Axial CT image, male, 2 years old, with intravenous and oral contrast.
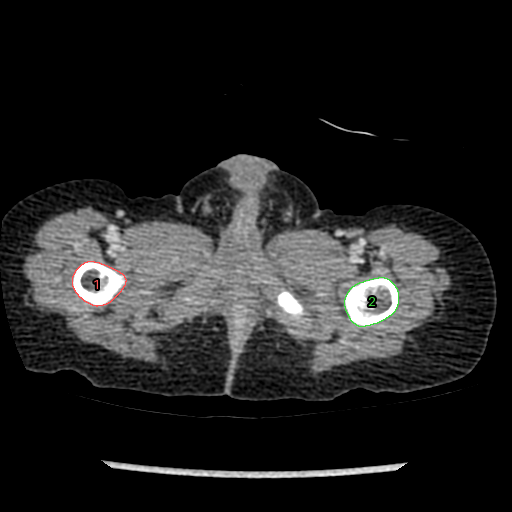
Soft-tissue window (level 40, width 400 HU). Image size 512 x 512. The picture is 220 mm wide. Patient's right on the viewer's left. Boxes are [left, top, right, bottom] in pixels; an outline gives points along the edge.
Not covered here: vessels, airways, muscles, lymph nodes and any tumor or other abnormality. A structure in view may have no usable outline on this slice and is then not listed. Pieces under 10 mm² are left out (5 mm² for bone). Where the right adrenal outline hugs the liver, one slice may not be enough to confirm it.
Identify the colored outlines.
1: right proximal femur
2: left proximal femur
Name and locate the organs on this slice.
Right proximal femur: [72, 261, 126, 306]
Left proximal femur: [344, 277, 398, 326]
Other bones: [278, 292, 301, 314]
Outer skin contour: outline 241,155 272,162 300,180 324,205 338,212 355,213 394,204 414,205 443,213 467,228 487,255 496,291 491,330 474,367 451,383 422,391 357,391 326,401 245,401 209,396 162,396 105,388 72,373 41,372 27,364 1,303 4,299 0,271 1,218 15,204 40,189 77,179 103,180 137,195 162,195 176,190 208,168